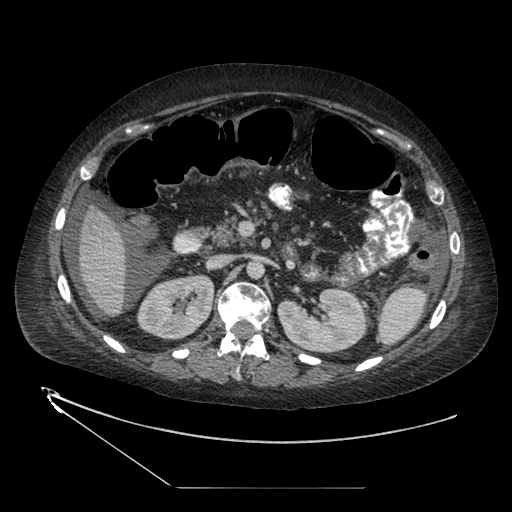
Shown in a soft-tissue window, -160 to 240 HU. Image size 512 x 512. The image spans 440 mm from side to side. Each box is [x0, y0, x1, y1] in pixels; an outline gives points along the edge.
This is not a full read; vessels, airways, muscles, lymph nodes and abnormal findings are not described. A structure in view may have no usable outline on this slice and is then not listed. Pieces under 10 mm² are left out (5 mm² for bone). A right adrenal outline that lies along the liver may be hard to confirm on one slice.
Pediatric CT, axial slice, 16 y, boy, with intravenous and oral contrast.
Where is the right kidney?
Outline 197,274 205,275 212,281 213,300 207,317 195,330 181,338 167,339 149,333 139,326 136,320 138,308 154,285 165,280.
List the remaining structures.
- Spinal canal: [232, 320, 253, 340]
- Liver: outline 90,204 98,207 109,218 123,242 124,293 121,312 117,317 109,315 94,304 80,275 78,264 80,232 84,214
- Spleen: [379, 286, 425, 345]
- Pancreas: [205, 220, 249, 248]
- Duodenum: [171, 228, 201, 253]; [282, 241, 299, 260]
- Small intestine: [265, 182, 308, 211]; outline 400,170 405,177 402,193 413,210 413,222 408,234 409,251 350,286 328,281 306,282 298,273 298,266 303,260 314,260 323,268 332,269 340,254 352,252 365,242 360,223 370,213 368,196 386,185
- Large intestine: outline 273,105 290,109 296,124 295,138 281,164 263,167 236,160 212,178 204,178 191,171 184,183 162,188 159,201 143,210 122,209 108,198 103,182 104,169 128,142 146,136 154,128 185,114 199,113 221,122 224,119 236,120 248,111; outline 329,112 343,115 373,141 382,142 395,154 398,164 387,181 360,192 336,191 318,182 309,166 309,136 316,119; [408, 247, 434, 271]
- Left kidney: outline 327,288 346,290 358,299 365,318 365,331 359,340 343,349 334,351 306,349 287,336 278,315 278,305 284,300 293,300 310,316 323,319 327,315 327,310 321,304 319,295
- Bones: [55, 208, 65, 229]; [58, 275, 70, 302]; [80, 166, 91, 179]; outline 105,335 119,343 124,351 120,352 110,346 103,338; [172, 348, 189, 358]; outline 236,282 248,282 257,286 264,293 269,301 268,317 258,330 255,329 251,322 244,318 237,321 228,330 236,338 233,339 232,342 235,345 238,343 240,348 219,356 217,353 221,350 221,341 228,331 218,311 218,300 223,292; outline 255,334 259,334 263,340 266,354 269,356 267,359 262,357 259,358 253,354 249,354 246,352 243,355 241,353 248,344 252,343 251,338; [299, 353, 320, 364]; outline 374,357 381,357 382,359 378,363 369,368 360,371 356,370 357,366 362,362; [428, 188, 443, 207]; outline 442,300 445,303 445,311 437,325 431,328 429,324 432,316; [450, 232, 459, 253]
- Skin surface: outline 229,62 308,66 357,78 406,106 437,139 479,209 497,276 499,301 495,322 485,345 471,361 438,381 393,397 332,407 266,411 169,399 142,387 63,365 41,355 28,343 16,315 14,279 34,204 58,160 100,113 129,92 174,72